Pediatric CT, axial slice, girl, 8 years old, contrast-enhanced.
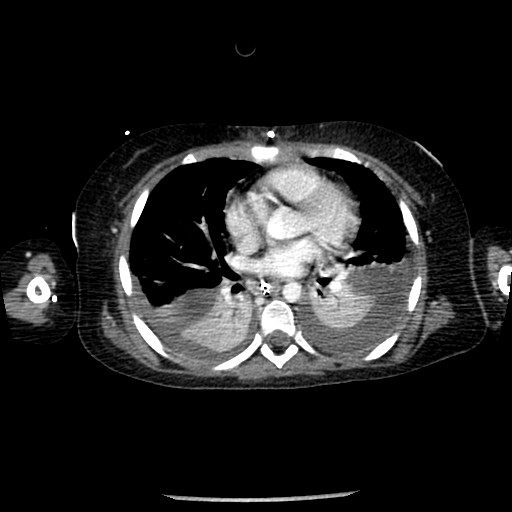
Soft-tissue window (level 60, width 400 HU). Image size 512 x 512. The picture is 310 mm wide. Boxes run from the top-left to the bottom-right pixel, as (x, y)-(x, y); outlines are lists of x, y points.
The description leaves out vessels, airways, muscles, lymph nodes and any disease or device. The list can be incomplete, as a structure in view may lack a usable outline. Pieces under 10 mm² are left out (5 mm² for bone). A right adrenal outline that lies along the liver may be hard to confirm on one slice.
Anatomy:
- Right lung: outline (212, 158) (243, 160) (254, 165) (225, 195) (221, 210) (224, 227) (220, 234) (224, 246) (221, 255) (212, 243) (203, 216) (197, 224) (209, 247) (209, 258) (220, 273) (220, 280) (212, 287) (192, 286) (162, 299) (152, 298) (143, 288) (142, 281) (146, 277) (132, 270) (130, 245) (134, 229) (152, 191) (168, 174) (180, 166) with a hole (187, 261) (205, 265) (210, 270) (196, 270) (180, 263) with a hole (157, 278) (165, 283) (157, 286) (152, 281)
- Heart: outline (287, 162) (305, 163) (328, 172) (349, 190) (355, 203) (354, 229) (347, 246) (302, 279) (279, 278) (247, 270) (238, 257) (226, 224) (226, 212) (231, 202) (268, 170)
- Esophagus: (250, 276)-(279, 298)
- Spinal canal: (269, 330)-(288, 346)
- Left lung: outline (315, 158) (332, 158) (358, 164) (370, 170) (384, 184) (401, 213) (405, 232) (403, 255) (397, 261) (356, 262) (362, 253) (354, 246) (362, 222) (360, 201) (353, 188) (340, 174) (315, 165) (312, 162)
- Bones: (26, 276)-(50, 303); (119, 257)-(131, 294); outline (146, 190) (147, 197) (145, 203) (136, 222) (134, 225) (132, 225) (131, 215) (135, 203) (141, 194); outline (135, 315) (148, 327) (158, 339) (166, 355) (163, 355) (156, 351) (142, 337) (134, 323); (184, 154)-(195, 163); outline (256, 334) (259, 334) (261, 337) (261, 342) (249, 356) (231, 368) (215, 369) (216, 366) (235, 357) (247, 348) (254, 340); (251, 146)-(278, 161); (261, 300)-(295, 335); outline (264, 344) (267, 345) (275, 356) (280, 356) (284, 354) (292, 344) (297, 348) (297, 351) (281, 367) (278, 367) (262, 353) (261, 348); (295, 332)-(313, 352); (333, 148)-(359, 162); outline (394, 335) (397, 336) (395, 341) (384, 353) (376, 358) (366, 359) (377, 346); outline (401, 202) (403, 202) (409, 210) (415, 223) (417, 231) (417, 243) (412, 239) (405, 224) (400, 206); (408, 277)-(421, 310); (497, 265)-(510, 294)
- Skin surface: outline (333, 120) (375, 124) (418, 143) (441, 164) (473, 224) (499, 226) (510, 231) (510, 299) (499, 326) (475, 346) (414, 371) (380, 379) (298, 389) (182, 389) (118, 373) (97, 360) (74, 335) (51, 343) (31, 343) (14, 333) (1, 298) (1, 254) (20, 242) (36, 238) (48, 240) (65, 254) (70, 254) (73, 247) (72, 219) (78, 196) (94, 171) (125, 141) (142, 132) (179, 123) (284, 126)